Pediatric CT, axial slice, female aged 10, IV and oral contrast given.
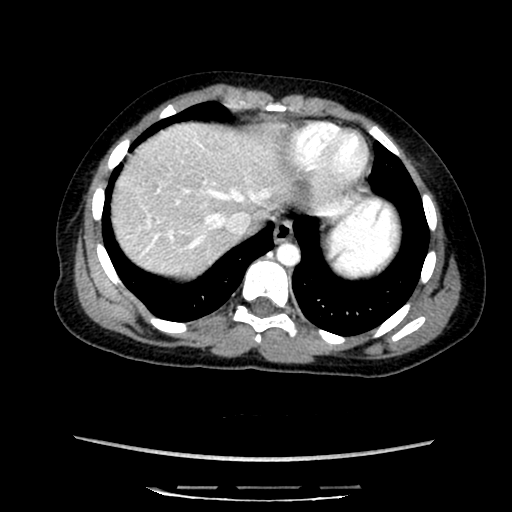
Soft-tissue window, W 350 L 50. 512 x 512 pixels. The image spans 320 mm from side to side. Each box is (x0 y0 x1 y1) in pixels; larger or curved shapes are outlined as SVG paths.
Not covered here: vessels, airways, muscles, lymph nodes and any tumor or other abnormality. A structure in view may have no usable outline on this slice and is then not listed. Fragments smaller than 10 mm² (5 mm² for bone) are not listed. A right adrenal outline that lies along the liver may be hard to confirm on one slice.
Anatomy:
[{"structure": "vertebral canal", "location": ["outline M259 298H267L271 301L273 309L268 316L260 317L253 312L252 305L254 301Z"]},
{"structure": "right lung", "location": ["outline M108 229L115 245L129 264V267L121 266L111 256L106 244L105 237L106 231Z", "outline M268 228L271 232V246L247 264L237 285L217 307L202 315L182 320L162 317L152 310L149 302L158 291L196 282L229 252Z", "outline M203 105L215 106L220 108L221 112L206 117L187 116V114L192 109Z"]},
{"structure": "left lung", "location": ["outline M378 145L397 158L417 191L427 225V247L417 280L396 310L363 331L335 333L309 319L296 297L293 277L302 260L299 234L303 228L314 233L326 269L349 286L372 282L392 265L401 251L405 230L398 205L372 179Z"]},
{"structure": "heart", "location": ["outline M314 118L333 119L354 126L366 136L371 147V166L366 177L350 191L327 199L312 198L302 190L284 162L278 145V134L284 126Z"]},
{"structure": "esophagus", "location": ["outline M280 221L288 222L293 230V235L291 239L283 242H278L274 238V229Z"]},
{"structure": "liver", "location": ["outline M186 122L227 127L279 122L276 148L294 189L292 195L277 206L254 233L233 244L190 277L150 271L135 263L121 247L112 218L114 190L134 151L161 130Z", "outline M353 193H357L359 195L358 199L345 212L335 219H327L320 217L308 211V203L311 201L328 202Z"]},
{"structure": "stomach", "location": ["outline M372 197L388 202L395 210L399 223L398 246L390 260L373 275L360 278L346 277L338 273L328 260L326 236L354 206Z"]},
{"structure": "bone", "location": ["outline M98 188H100L103 191L104 199L101 215L98 219H95L92 213V199L94 193Z", "outline M98 245L104 248L111 262L118 280L115 283L107 276L101 266L97 256Z", "outline M125 140L128 141L126 153L116 165L110 168L108 166V160L111 153L120 143Z", "outline M152 319L181 323L185 326V330L178 333L166 332L156 327L152 323Z", "(160 105 175 117)", "outline M239 306H243L249 314L259 318L276 316L283 313L293 323L295 333L291 335L288 331L283 328L276 326L268 327L258 332L249 323L234 319V315Z", "outline M259 261H270L276 263L285 272L288 282L287 298L282 306L278 305L266 295H258L250 300L244 297V284L248 270L252 265Z", "(254 337 261 344)", "(266 105 285 111)", "(319 330 343 344)", "outline M374 126L382 132L395 146L398 151L397 153L391 151L370 133V130Z", "outline M406 305H408L409 307L407 313L403 318L388 331L376 336L375 334L381 325Z", "outline M420 317H423L424 321L418 328L395 341L392 339V337L407 324Z", "outline M431 252H433L435 255L434 267L429 278L426 281H423L421 276L422 268L427 255Z", "outline M425 195L430 199L433 204L436 214V224L433 229L428 224L424 210L423 197Z"]},
{"structure": "body surface (skin)", "location": ["outline M213 70L310 78L347 86L390 108L425 140L456 182L483 254V309L474 327L461 340L405 371L382 377H350L156 365L93 347L65 327L54 303L58 274L56 225L62 199L76 168L103 130L139 96L168 80Z"]}]